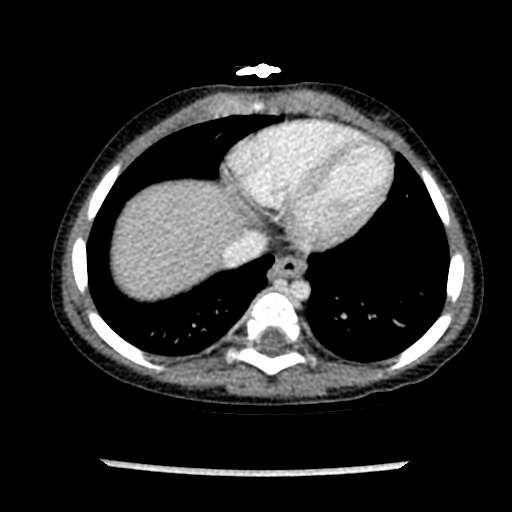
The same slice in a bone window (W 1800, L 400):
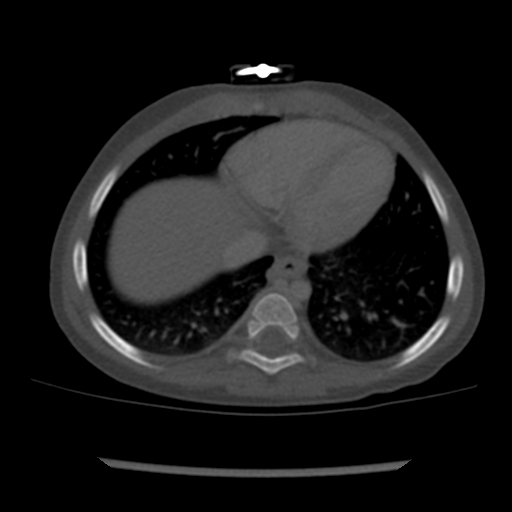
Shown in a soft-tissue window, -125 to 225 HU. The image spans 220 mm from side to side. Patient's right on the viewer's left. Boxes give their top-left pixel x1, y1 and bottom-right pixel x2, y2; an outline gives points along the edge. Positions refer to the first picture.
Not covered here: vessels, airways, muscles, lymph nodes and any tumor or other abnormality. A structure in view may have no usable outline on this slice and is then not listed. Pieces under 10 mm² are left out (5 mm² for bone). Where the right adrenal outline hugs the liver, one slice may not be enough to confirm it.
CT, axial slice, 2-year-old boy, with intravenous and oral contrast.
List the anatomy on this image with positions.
[{"structure": "right lung", "location": ["outline [231, 116, 274, 116, 276, 120, 234, 141, 221, 156, 212, 175, 155, 179, 130, 194, 111, 224, 105, 249, 105, 268, 115, 293, 122, 300, 142, 307, 174, 301, 219, 274, 235, 272, 269, 256, 272, 260, 265, 270, 265, 283, 221, 334, 207, 337, 197, 349, 180, 349, 179, 334, 169, 345, 160, 345, 153, 339, 154, 329, 147, 339, 130, 341, 104, 318, 90, 288, 88, 242, 98, 213, 118, 179, 161, 140, 192, 126] with a hole [192, 320, 205, 325, 208, 331, 201, 334, 193, 330, 192, 336, 187, 338]"]},
{"structure": "liver", "location": ["outline [167, 182, 224, 187, 254, 212, 260, 224, 229, 239, 214, 267, 197, 279, 161, 295, 138, 297, 121, 284, 114, 271, 116, 229, 124, 211, 139, 194]"]},
{"structure": "heart", "location": ["outline [291, 121, 326, 121, 350, 126, 376, 139, 392, 154, 391, 182, 382, 202, 356, 230, 326, 248, 307, 249, 295, 244, 276, 212, 244, 197, 222, 174, 221, 165, 238, 142, 268, 126]"]},
{"structure": "spinal canal", "location": ["outline [270, 327, 279, 327, 282, 329, 284, 333, 285, 343, 282, 350, 278, 353, 264, 352, 260, 348, 257, 341, 258, 335]"]},
{"structure": "esophagus", "location": ["x1=275 y1=256 x2=306 y2=277"]},
{"structure": "left lung", "location": ["outline [398, 156, 411, 167, 425, 187, 441, 223, 448, 258, 443, 302, 432, 323, 399, 351, 378, 359, 345, 357, 320, 340, 308, 319, 308, 303, 312, 294, 308, 270, 313, 257, 331, 256, 358, 235, 388, 200, 396, 177] with a hole [341, 309, 349, 315, 346, 322, 332, 318] with a hole [392, 316, 407, 326, 403, 330, 397, 328, 390, 321]"]},
{"structure": "skeleton", "location": ["outline [78, 239, 80, 239, 83, 242, 85, 247, 87, 280, 86, 284, 83, 287, 83, 290, 81, 290, 76, 283, 72, 265, 72, 252, 74, 245]", "outline [116, 166, 118, 167, 118, 169, 115, 179, 95, 214, 90, 218, 88, 216, 88, 210, 92, 196, 104, 177]", "outline [92, 313, 97, 315, 119, 337, 137, 349, 145, 361, 158, 368, 139, 364, 122, 355, 112, 347, 100, 336, 92, 325, 90, 320, 90, 314]", "outline [248, 348, 251, 348, 269, 358, 296, 353, 301, 356, 304, 360, 284, 367, 275, 373, 268, 373, 252, 363, 229, 355, 231, 353, 237, 355, 241, 351]", "outline [269, 293, 278, 293, 284, 296, 292, 305, 297, 319, 295, 324, 298, 327, 298, 334, 295, 339, 291, 339, 278, 325, 268, 325, 254, 338, 250, 339, 248, 337, 248, 322, 255, 318, 252, 315, 253, 307, 263, 296]", "outline [443, 316, 449, 316, 450, 319, 446, 328, 437, 340, 426, 351, 412, 361, 402, 366, 394, 367, 400, 360, 402, 354, 419, 340]", "x1=422 y1=171 x2=448 y2=223", "outline [456, 255, 459, 255, 463, 262, 463, 277, 460, 291, 454, 300, 452, 296, 448, 294, 447, 284, 450, 263]"]},
{"structure": "outer skin contour", "location": ["outline [254, 73, 294, 81, 340, 84, 375, 98, 412, 127, 453, 185, 477, 241, 483, 270, 483, 299, 477, 323, 466, 343, 426, 379, 386, 393, 322, 405, 261, 408, 190, 402, 144, 391, 112, 377, 88, 360, 60, 326, 50, 291, 54, 241, 72, 195, 103, 147, 136, 114, 170, 94, 195, 86, 231, 82]"]}]